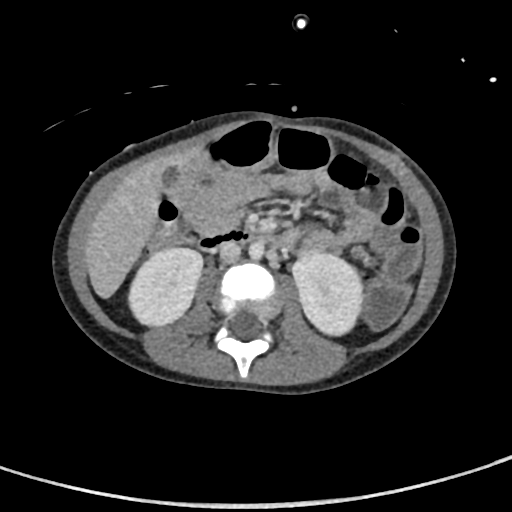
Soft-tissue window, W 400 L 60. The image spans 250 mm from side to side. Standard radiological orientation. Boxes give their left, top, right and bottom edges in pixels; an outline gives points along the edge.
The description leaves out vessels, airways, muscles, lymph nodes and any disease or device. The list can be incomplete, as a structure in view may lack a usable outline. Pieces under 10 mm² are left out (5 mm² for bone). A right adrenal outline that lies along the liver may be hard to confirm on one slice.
Axial CT, 3 y, male, contrast given.
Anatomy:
[{"structure": "liver", "location": ["outline (193, 148) (196, 150) (190, 157) (167, 163) (160, 170) (152, 227) (118, 285) (108, 296) (101, 295) (92, 281) (87, 253) (89, 231) (101, 207) (122, 179) (136, 168)"]},
{"structure": "gallbladder", "location": ["left=159, top=162, right=183, bottom=190"]},
{"structure": "duodenum", "location": ["outline (233, 228) (239, 228) (251, 232) (264, 232) (271, 234) (277, 237) (277, 242) (272, 243) (259, 239) (247, 243) (227, 242) (219, 246) (215, 253) (204, 251) (198, 246) (198, 240) (200, 238) (224, 232)"]},
{"structure": "small intestine", "location": ["outline (200, 146) (206, 148) (209, 161) (214, 166) (246, 172) (313, 174) (326, 170) (338, 152) (352, 154) (383, 177) (385, 199) (376, 218) (384, 229) (397, 231) (396, 240) (382, 257) (362, 242) (347, 244) (339, 255) (322, 250) (293, 255) (280, 244) (279, 235) (283, 230) (310, 224) (337, 231) (341, 213) (319, 204) (315, 191) (292, 197) (284, 190) (269, 197) (253, 199) (237, 226) (198, 235) (185, 226) (179, 208) (166, 193) (184, 183) (183, 162) (192, 157)"]},
{"structure": "large intestine", "location": ["outline (164, 198) (168, 199) (176, 206) (183, 225) (195, 237) (196, 244) (193, 247) (187, 245) (176, 245) (163, 248) (150, 255) (139, 264) (137, 262) (137, 257) (154, 227) (159, 202)", "outline (260, 118) (280, 126) (313, 130) (329, 136) (335, 143) (331, 162) (317, 171) (294, 172) (281, 169) (275, 163) (261, 169) (240, 170) (219, 167) (211, 161) (210, 146) (217, 137) (248, 120)", "outline (391, 184) (397, 185) (403, 191) (407, 221) (421, 232) (422, 251) (419, 265) (409, 277) (412, 291) (407, 305) (390, 325) (374, 331) (362, 319) (361, 311) (368, 281) (382, 271) (382, 262) (398, 240) (398, 229) (388, 229) (378, 221) (379, 214) (386, 204) (388, 186)"]},
{"structure": "right kidney", "location": ["outline (174, 247) (189, 248) (202, 257) (201, 271) (193, 297) (187, 309) (176, 320) (164, 325) (145, 325) (138, 321) (130, 307) (128, 297) (130, 286) (149, 258) (162, 250)"]},
{"structure": "left kidney", "location": ["outline (313, 252) (340, 258) (350, 264) (361, 277) (361, 309) (352, 327) (344, 334) (333, 335) (322, 331) (309, 320) (302, 308) (291, 267) (301, 256)"]},
{"structure": "bones", "location": ["outline (222, 329) (225, 330) (230, 338) (243, 343) (248, 343) (254, 340) (263, 340) (267, 343) (267, 348) (252, 359) (249, 364) (247, 373) (244, 376) (240, 373) (238, 365) (234, 358) (218, 346) (217, 335)", "left=222, top=264, right=273, bottom=310"]},
{"structure": "skin surface", "location": ["outline (233, 112) (261, 112) (287, 118) (336, 118) (358, 124) (400, 148) (419, 165) (439, 191) (455, 234) (455, 270) (451, 286) (431, 326) (404, 353) (380, 369) (338, 387) (297, 395) (186, 385) (149, 375) (113, 357) (99, 347) (66, 310) (54, 281) (52, 251) (60, 221) (84, 179) (105, 160) (135, 142) (194, 120)"]}]